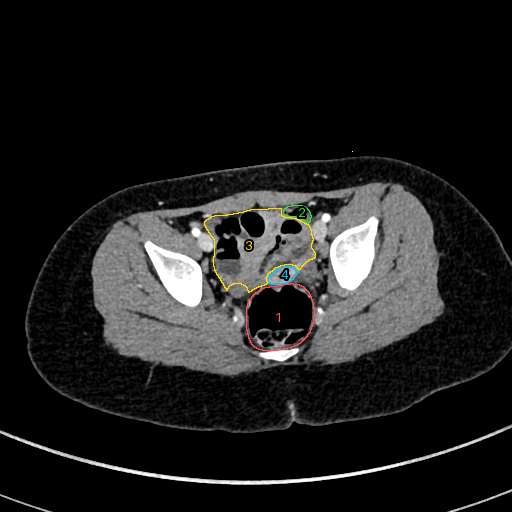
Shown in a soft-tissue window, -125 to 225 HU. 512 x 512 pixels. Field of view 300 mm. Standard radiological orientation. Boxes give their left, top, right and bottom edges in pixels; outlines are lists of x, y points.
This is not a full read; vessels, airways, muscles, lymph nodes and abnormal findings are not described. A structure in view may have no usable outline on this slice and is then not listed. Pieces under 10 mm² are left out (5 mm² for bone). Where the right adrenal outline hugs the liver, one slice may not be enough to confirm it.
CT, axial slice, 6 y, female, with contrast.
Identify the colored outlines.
1: rectum
2: large bowel
3: small bowel
4: uterus with cervix
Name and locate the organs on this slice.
Small bowel: outline (268, 208) (281, 208) (283, 216) (297, 218) (309, 225) (315, 257) (300, 269) (291, 264) (276, 267) (267, 275) (266, 284) (249, 292) (240, 283) (234, 283) (226, 290) (214, 270) (214, 240) (204, 221) (214, 215)
Large bowel: outline (291, 205) (305, 206) (310, 212) (310, 221) (308, 223) (298, 217) (284, 215) (284, 208)
Rectum: outline (290, 283) (303, 286) (311, 296) (314, 315) (310, 332) (300, 343) (291, 347) (277, 350) (262, 350) (254, 347) (246, 330) (248, 300) (261, 288)
Uterus with cervix: outline (284, 266) (291, 266) (295, 268) (297, 272) (294, 278) (284, 283) (269, 283) (268, 277) (274, 271)
Gonads: left=229, top=285, right=246, bottom=298; outline (311, 261) (314, 261) (316, 263) (317, 273) (312, 282) (306, 283) (301, 279) (300, 272) (304, 266)
Bone: outline (147, 241) (165, 250) (185, 255) (200, 267) (202, 288) (200, 300) (196, 305) (188, 306) (182, 303) (167, 290) (145, 248); left=261, top=349, right=297, bottom=360; outline (371, 217) (377, 220) (377, 227) (373, 242) (374, 254) (369, 271) (355, 288) (344, 288) (339, 284) (335, 276) (331, 264) (330, 247) (341, 233) (365, 223)
Body surface (skin): outline (351, 156) (394, 158) (444, 179) (484, 216) (510, 252) (511, 351) (486, 373) (393, 415) (336, 425) (301, 425) (261, 433) (187, 431) (109, 415) (64, 397) (39, 375) (30, 360) (24, 339) (28, 299) (56, 241) (94, 204) (129, 186) (155, 180) (271, 162)